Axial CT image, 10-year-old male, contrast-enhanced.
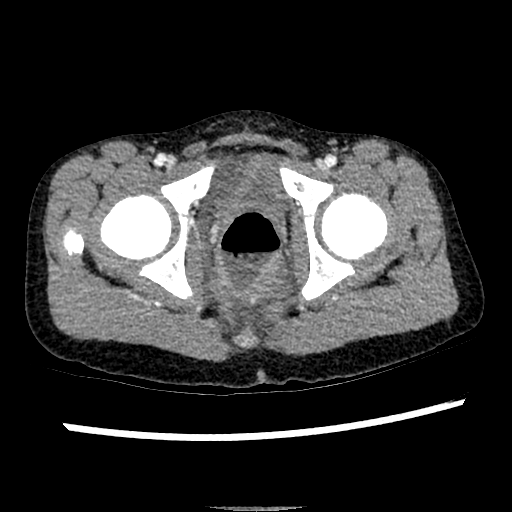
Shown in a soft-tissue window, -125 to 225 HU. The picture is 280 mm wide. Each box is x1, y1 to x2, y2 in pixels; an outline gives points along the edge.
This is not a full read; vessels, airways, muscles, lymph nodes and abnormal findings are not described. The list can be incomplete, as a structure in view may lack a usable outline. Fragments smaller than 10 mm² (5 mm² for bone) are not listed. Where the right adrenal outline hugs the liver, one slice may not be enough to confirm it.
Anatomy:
[{"structure": "upper right femur", "location": ["x1=63 y1=230 x2=84 y2=255", "outline [139, 194, 149, 195, 162, 204, 171, 221, 171, 235, 161, 252, 146, 259, 135, 260, 123, 257, 109, 249, 102, 242, 99, 229, 103, 218, 115, 204]"]},
{"structure": "rectum", "location": ["outline [245, 210, 263, 212, 273, 221, 285, 252, 280, 286, 256, 305, 239, 303, 226, 293, 218, 276, 216, 263, 216, 245, 222, 231, 237, 214]"]},
{"structure": "bladder", "location": ["x1=235 y1=153 x2=283 y2=208"]},
{"structure": "head of the left femur", "location": ["outline [348, 193, 361, 194, 376, 203, 384, 211, 388, 223, 382, 243, 357, 260, 345, 259, 335, 254, 325, 244, 321, 233, 321, 221, 326, 207, 336, 198]"]},
{"structure": "remaining bones", "location": ["outline [209, 166, 213, 170, 207, 191, 200, 198, 192, 201, 188, 208, 189, 219, 184, 250, 184, 271, 192, 293, 184, 299, 139, 273, 145, 265, 167, 253, 179, 238, 179, 214, 161, 192, 162, 186, 183, 179]", "outline [283, 167, 332, 186, 330, 194, 317, 205, 313, 214, 314, 235, 324, 251, 334, 259, 349, 264, 354, 271, 318, 296, 308, 300, 302, 294, 302, 288, 307, 281, 310, 269, 305, 215, 299, 201, 289, 195, 284, 187, 280, 173, 280, 169]"]},
{"structure": "body surface (skin)", "location": ["outline [237, 110, 270, 112, 321, 130, 389, 138, 428, 159, 447, 187, 480, 277, 483, 308, 475, 326, 426, 353, 361, 375, 244, 389, 165, 385, 121, 377, 60, 359, 46, 350, 30, 328, 24, 301, 28, 217, 34, 192, 46, 170, 67, 153, 99, 140, 173, 130]"]}]